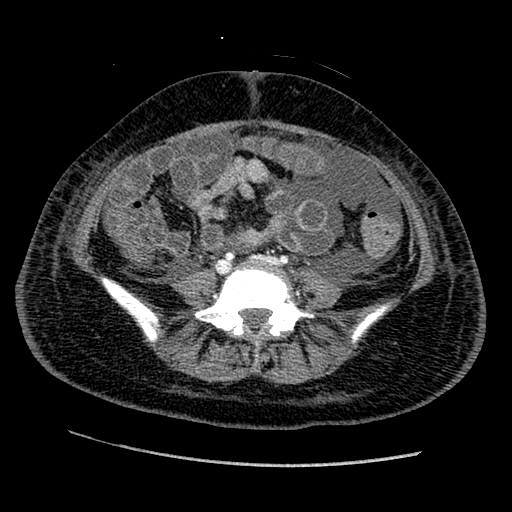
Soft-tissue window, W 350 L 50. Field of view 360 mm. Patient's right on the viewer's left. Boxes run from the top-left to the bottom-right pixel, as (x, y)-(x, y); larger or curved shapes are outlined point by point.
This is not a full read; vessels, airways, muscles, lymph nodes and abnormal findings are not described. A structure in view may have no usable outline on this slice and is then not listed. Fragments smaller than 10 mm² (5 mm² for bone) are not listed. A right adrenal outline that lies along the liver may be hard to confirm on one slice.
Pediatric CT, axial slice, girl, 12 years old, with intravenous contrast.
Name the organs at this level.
Large intestine and small intestine.
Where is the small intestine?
Outline (184, 155) (198, 164) (202, 184) (206, 189) (220, 177) (235, 157) (255, 157) (269, 171) (269, 179) (265, 182) (248, 181) (255, 192) (252, 199) (244, 197) (238, 185) (234, 185) (216, 199) (227, 209) (226, 217) (210, 220) (225, 234) (225, 242) (217, 251) (202, 246) (198, 236) (199, 217) (176, 195) (171, 167) (175, 160); outline (289, 181) (301, 185) (316, 184) (335, 196) (343, 215) (340, 235) (326, 251) (312, 256) (298, 254) (275, 241) (269, 241) (248, 253) (235, 251) (230, 244) (233, 231) (244, 228) (261, 232) (272, 216) (265, 204) (266, 196).
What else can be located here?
Large intestine: outline (145, 195) (153, 198) (164, 216) (168, 235) (164, 246) (151, 257) (149, 262) (140, 264) (123, 255) (109, 240) (104, 229) (103, 214) (112, 205) (122, 204); outline (256, 136) (269, 136) (281, 141) (305, 145) (317, 152) (321, 159) (321, 167) (313, 173) (303, 173) (285, 167) (277, 161) (257, 153) (241, 151) (238, 148) (238, 138); (360, 209)-(400, 258)
Skeleton: outline (104, 279) (119, 286) (146, 307) (155, 316) (156, 320) (154, 322) (151, 320) (147, 322) (155, 330) (156, 335) (153, 339) (151, 340) (149, 338) (138, 321) (141, 318) (132, 312) (123, 303) (119, 302) (111, 294) (103, 281); outline (244, 269) (260, 270) (275, 276) (286, 287) (288, 297) (284, 302) (292, 303) (301, 314) (311, 316) (299, 316) (291, 330) (281, 330) (278, 335) (270, 332) (272, 326) (267, 322) (272, 311) (265, 306) (243, 307) (238, 311) (242, 321) (240, 334) (235, 334) (232, 328) (225, 330) (210, 321) (205, 321) (204, 314) (200, 316) (202, 319) (197, 317) (196, 312) (215, 304) (228, 277) (235, 271); outline (382, 308) (383, 311) (364, 328) (356, 339) (354, 339) (354, 333) (365, 318) (369, 314) (375, 313) (381, 310)
Outer skin contour: outline (222, 70) (296, 74) (344, 93) (373, 113) (400, 138) (427, 166) (449, 196) (477, 265) (485, 299) (486, 321) (483, 343) (472, 366) (458, 383) (435, 400) (402, 415) (360, 425) (316, 425) (291, 431) (231, 429) (136, 411) (99, 399) (54, 377) (31, 353) (20, 328) (14, 292) (34, 229) (59, 178) (81, 153) (151, 95) (185, 78)